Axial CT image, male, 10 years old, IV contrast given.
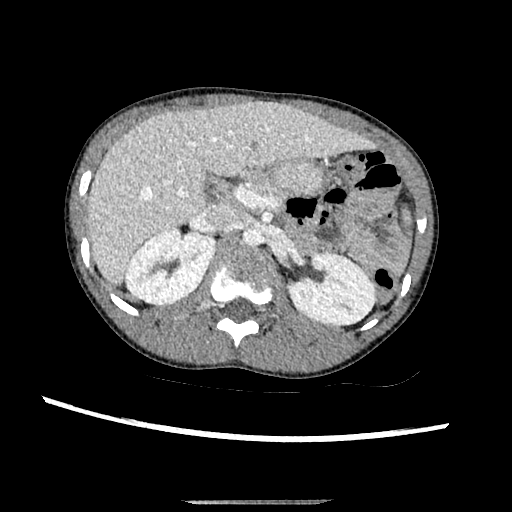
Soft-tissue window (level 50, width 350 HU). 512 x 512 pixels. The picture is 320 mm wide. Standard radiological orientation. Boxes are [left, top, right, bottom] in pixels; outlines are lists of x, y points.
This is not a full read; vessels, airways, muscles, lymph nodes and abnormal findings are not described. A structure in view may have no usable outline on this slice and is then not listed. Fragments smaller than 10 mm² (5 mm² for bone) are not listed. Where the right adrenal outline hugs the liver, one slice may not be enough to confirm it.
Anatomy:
- Spinal canal: [227, 298, 253, 321]
- Liver: outline 254,100 295,106 361,134 375,147 283,159 250,166 232,176 206,169 203,179 205,206 186,222 148,236 128,258 121,284 110,284 96,264 86,231 90,188 110,147 126,131 160,112 204,109
- Spleen: [401, 204, 412, 227]
- Stomach: [242, 159, 325, 194]
- Pancreas: outline 243,181 250,181 279,188 283,190 285,193 283,201 279,205 274,205 264,200 256,193 250,191 243,191 239,188 239,183
- Duodenum: [215, 175, 241, 204]
- Small intestine: outline 330,178 337,180 365,213 378,214 397,205 401,224 413,230 409,258 399,279 382,265 367,272 352,258 336,251 322,250 304,255 278,225 279,207 288,192 317,195 326,188
- Large intestine: outline 363,149 384,151 399,172 402,181 396,201 377,213 362,210 349,189 335,176 332,168 332,161 338,154; [370, 267, 397, 305]
- Right kidney: outline 170,228 177,228 182,239 188,232 211,236 216,245 203,277 188,295 168,305 154,305 130,292 126,286 125,272 130,260 144,242
- Left kidney: outline 320,252 331,252 350,259 365,272 373,284 373,305 360,320 348,325 325,324 304,316 295,308 288,287 301,278 322,282 324,274 311,264 311,257
- Bones: [79, 171, 90, 195]; [81, 238, 89, 266]; [110, 294, 137, 315]; outline 224,267 225,274 230,279 235,282 240,282 243,284 247,283 255,293 262,292 266,288 268,288 271,294 270,299 267,302 261,304 257,304 249,298 242,295 237,295 226,301 218,301 215,299 210,290 211,286 216,276 216,273 220,272; outline 224,318 228,318 237,324 240,324 248,320 253,320 258,325 258,330 256,333 250,333 245,335 236,345 234,339 229,333 225,330 218,329 217,327 218,322; [362, 319, 377, 329]; [401, 274, 410, 295]; [417, 218, 425, 232]
- Skin surface: outline 202,86 307,94 349,104 395,132 425,167 435,193 439,223 437,246 427,283 404,321 350,365 324,376 306,379 275,377 235,367 172,367 143,355 129,345 104,320 83,290 66,244 64,203 72,170 84,144 107,118 134,102 173,90